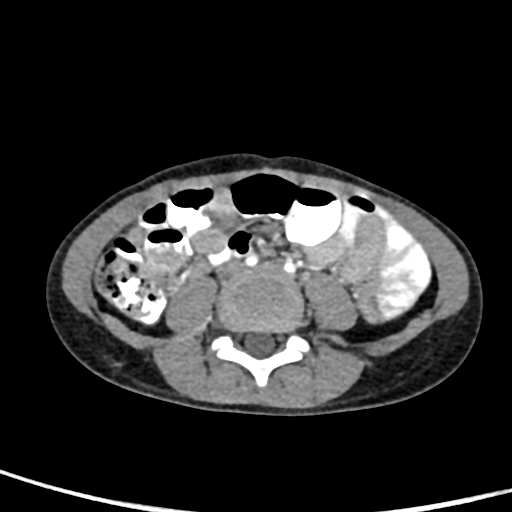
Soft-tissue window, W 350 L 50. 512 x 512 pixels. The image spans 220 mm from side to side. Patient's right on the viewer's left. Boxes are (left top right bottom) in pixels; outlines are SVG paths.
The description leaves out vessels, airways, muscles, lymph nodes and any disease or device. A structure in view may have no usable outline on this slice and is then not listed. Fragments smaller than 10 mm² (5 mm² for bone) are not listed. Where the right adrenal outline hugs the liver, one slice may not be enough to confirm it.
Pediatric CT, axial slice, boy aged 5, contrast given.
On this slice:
- Large bowel: outline M166 227L177 228L187 235L192 254L177 276L163 312L149 325L124 316L103 298L94 286L93 273L102 251L114 237L130 228L152 230Z; outline M365 289H369L372 291L375 305L384 319L382 322L369 323L362 317L358 309V298L360 293Z
- Small bowel: outline M258 171L357 192L375 200L422 245L430 266L425 290L404 312L387 319L378 307L371 286L354 288L332 272L311 265L303 250L287 240L284 225L269 218H255L250 222L254 242L249 255L232 259L191 279L186 275L194 253L189 235L174 225L148 228L135 221L145 208L176 190L218 185Z
- Bone: outline M292 336H296L305 341L308 349L300 353V359L274 367L267 375L266 382L262 386L257 383L256 378L249 369L240 363L219 357L217 355L218 350L212 347L215 340L221 337H228L232 342V346L237 350L256 360H264L283 351L286 348L288 340Z
- Body surface (skin): outline M240 153L298 157L339 168L403 196L456 234L477 268L482 312L471 349L447 378L421 394L380 407L307 416L258 415L197 409L141 395L99 377L70 353L54 329L46 301L50 264L67 234L108 197L158 171L199 158Z